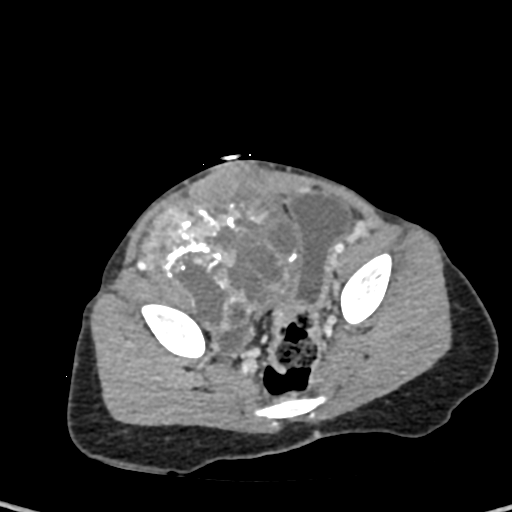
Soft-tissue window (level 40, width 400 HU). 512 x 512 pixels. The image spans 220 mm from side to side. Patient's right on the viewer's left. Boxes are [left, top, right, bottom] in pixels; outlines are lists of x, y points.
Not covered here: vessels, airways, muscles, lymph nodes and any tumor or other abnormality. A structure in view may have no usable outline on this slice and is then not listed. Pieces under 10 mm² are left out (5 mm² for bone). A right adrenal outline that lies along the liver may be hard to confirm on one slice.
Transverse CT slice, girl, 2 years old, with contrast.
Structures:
| Structure | Location |
|---|---|
| Large intestine | outline 294,307 315,311 319,316 322,352 320,359 316,363 282,363 270,356 267,351 273,331 |
| Urinary bladder | outline 307,190 319,190 337,196 350,206 355,216 355,226 333,249 327,292 318,308 303,307 290,299 298,266 299,240 286,198 |
| Rectum | outline 266,359 271,359 285,366 313,366 313,375 307,389 302,393 284,397 267,396 262,390 259,377 260,368 263,361 |
| Skeleton | outline 150,304 158,304 176,309 193,320 204,340 203,353 199,357 190,358 175,354 166,348 151,330 142,313 142,308; outline 319,397 324,398 324,400 321,403 309,411 290,417 276,418 268,417 265,415 258,415 256,413 256,411 258,410 285,401 315,399; outline 382,254 387,254 391,259 390,274 384,295 377,307 366,318 354,324 350,323 344,317 341,309 341,295 350,280 370,260 |
| Outer skin contour | outline 231,158 276,162 334,180 377,206 422,227 439,242 483,303 497,339 496,361 489,378 441,425 417,436 383,433 337,435 281,453 223,461 179,475 115,467 92,459 78,448 67,422 71,371 84,312 108,261 137,218 159,196 186,178 |